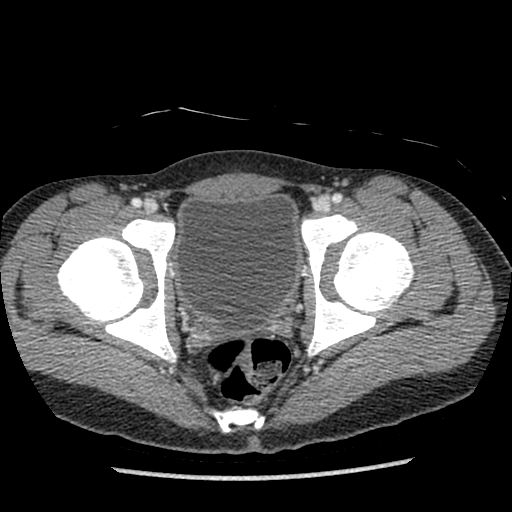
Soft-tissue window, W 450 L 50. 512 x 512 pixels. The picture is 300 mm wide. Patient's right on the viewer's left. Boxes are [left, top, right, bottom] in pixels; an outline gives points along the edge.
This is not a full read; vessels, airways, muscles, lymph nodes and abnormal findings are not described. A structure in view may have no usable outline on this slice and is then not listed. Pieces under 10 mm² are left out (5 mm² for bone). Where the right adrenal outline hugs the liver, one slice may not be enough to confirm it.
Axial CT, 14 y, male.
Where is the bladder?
Outline 279,193 289,196 296,205 302,248 300,280 289,306 272,323 249,332 231,333 204,325 183,304 176,287 174,254 180,233 180,207 194,196 237,199.
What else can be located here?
Head of the right femur: outline 93,238 110,238 124,244 133,256 142,284 141,295 136,304 123,315 110,320 98,320 86,315 68,298 58,281 58,272 69,255 80,244
Rectum: outline 262,334 277,336 291,347 293,359 286,375 276,389 259,403 247,405 222,402 216,390 216,376 206,361 208,352 230,338
Head of the left femur: outline 368,232 384,234 397,241 406,251 413,270 411,280 396,300 389,306 374,311 364,310 347,302 335,284 346,245 353,237
Remaining bones: outline 136,219 170,222 175,230 173,242 165,257 163,291 165,332 176,356 174,361 105,330 108,323 122,320 140,308 148,308 157,296 158,282 151,253 145,248 132,245 121,235 122,230; outline 238,409 254,410 257,413 258,418 262,417 264,419 262,425 259,428 257,428 255,426 255,420 242,425 239,425 232,421 227,426 229,428 229,431 224,431 214,415 214,412 223,413; outline 336,214 354,222 357,229 342,240 326,246 320,269 319,290 328,302 340,302 354,312 377,317 370,328 309,355 308,348 314,334 315,292 308,259 310,255 301,228 305,220
Body surface (skin): outline 219,150 259,150 339,168 392,170 431,182 464,204 490,233 511,264 510,298 489,359 473,389 447,407 396,425 340,441 269,455 196,455 169,451 87,431 57,415 23,362 1,299 1,217 25,194 50,182 83,176 143,174 189,156